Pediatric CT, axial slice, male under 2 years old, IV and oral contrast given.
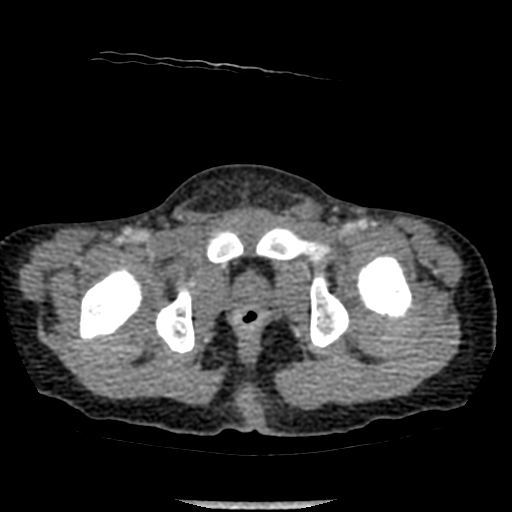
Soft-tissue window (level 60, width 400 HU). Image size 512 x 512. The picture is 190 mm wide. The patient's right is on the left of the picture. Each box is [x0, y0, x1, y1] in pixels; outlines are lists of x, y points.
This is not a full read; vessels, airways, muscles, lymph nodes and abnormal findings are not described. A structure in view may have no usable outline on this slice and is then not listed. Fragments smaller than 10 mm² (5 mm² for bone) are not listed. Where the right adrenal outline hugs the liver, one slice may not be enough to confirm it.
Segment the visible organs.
Right proximal femur: outline 119,270 127,270 138,284 140,300 137,308 111,333 97,333 88,338 83,337 80,334 83,297 95,285
Prostate: outline 246,271 255,271 267,280 267,294 262,300 244,301 237,299 232,293 232,285 235,278
Rectum: outline 247,304 261,306 267,312 267,320 264,326 258,333 251,335 249,337 243,336 238,331 234,321 234,312 239,307
Left proximal femur: outline 381,256 390,256 396,261 411,295 407,308 397,315 385,315 370,310 366,306 358,289 358,279 361,270 371,261
Other bones: outline 182,291 186,291 191,298 190,318 194,332 194,344 189,351 181,353 174,351 158,333 156,320 161,310 173,303; outline 225,232 230,232 237,237 241,244 241,253 223,262 213,262 208,257 208,247 213,239 219,234; outline 274,229 287,230 298,240 309,245 314,245 321,251 318,256 315,256 310,251 301,251 289,259 278,259 259,254 256,251 258,243 268,232; outline 318,277 323,279 327,291 339,301 348,316 347,327 345,330 336,339 323,347 315,345 310,336 312,312 311,287 314,279
Outer skin contour: outline 242,163 291,172 352,202 433,218 454,228 476,248 493,286 496,332 479,379 460,403 441,411 383,421 322,437 280,438 249,433 190,436 89,417 51,397 36,384 1,308 1,303 4,303 0,272 1,236 36,224 133,214 153,206 203,170